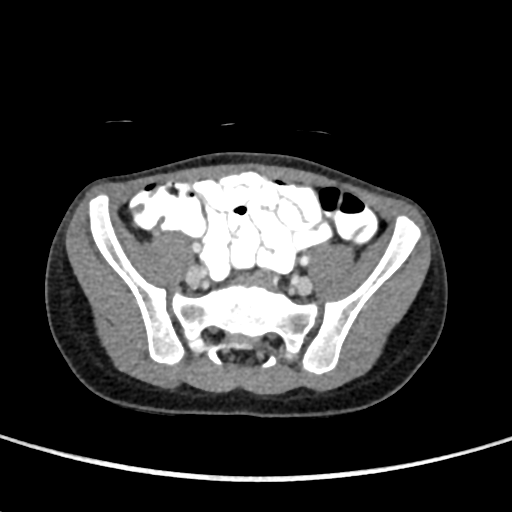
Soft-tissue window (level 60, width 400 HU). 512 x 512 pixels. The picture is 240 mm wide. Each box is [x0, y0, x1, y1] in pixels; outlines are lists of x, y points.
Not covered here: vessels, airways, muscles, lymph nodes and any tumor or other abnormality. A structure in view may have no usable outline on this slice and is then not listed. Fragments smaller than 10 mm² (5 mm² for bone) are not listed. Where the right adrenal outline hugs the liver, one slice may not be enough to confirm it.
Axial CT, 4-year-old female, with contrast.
Anatomy:
Large intestine at outline 162,180 183,180 193,189 199,200 205,223 200,236 194,237 180,231 153,235 134,222 128,206 129,201 145,185; [316, 185, 378, 245]. Small intestine: outline 245,170 311,187 321,215 333,229 333,235 299,251 290,273 279,273 263,266 246,269 233,266 225,279 215,281 199,257 207,218 193,183. The bones are at outline 101,195 107,197 111,226 125,256 148,283 165,291 165,308 183,349 181,358 175,363 162,363 150,355 146,327 136,298 130,287 106,260 94,240 90,226 90,202; outline 231,286 256,286 282,294 298,305 313,304 317,309 313,324 298,350 290,352 284,338 274,331 251,336 231,333 216,325 208,325 200,331 198,337 203,343 203,349 192,348 174,312 174,296 179,294 198,298; [208, 347, 219, 363]; [265, 358, 274, 365]; outline 400,216 409,219 419,229 419,237 413,248 359,310 341,344 335,365 322,373 307,370 303,364 304,355 320,330 326,304 352,294 370,276 385,253. Skin surface at outline 217,152 275,153 310,160 400,194 426,214 437,235 445,265 445,318 429,355 392,395 365,410 327,418 180,417 113,405 88,389 70,369 50,330 44,289 50,247 71,203 84,188 102,178.